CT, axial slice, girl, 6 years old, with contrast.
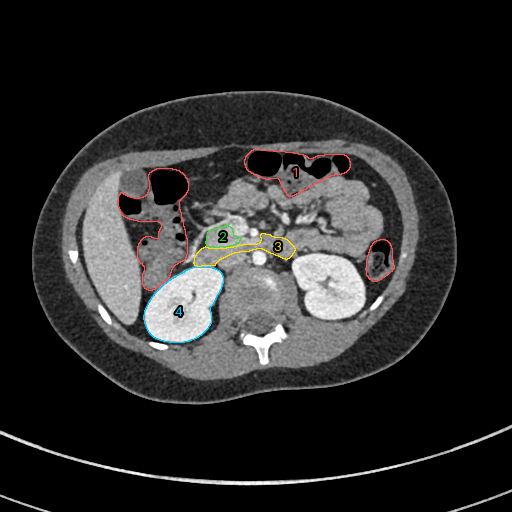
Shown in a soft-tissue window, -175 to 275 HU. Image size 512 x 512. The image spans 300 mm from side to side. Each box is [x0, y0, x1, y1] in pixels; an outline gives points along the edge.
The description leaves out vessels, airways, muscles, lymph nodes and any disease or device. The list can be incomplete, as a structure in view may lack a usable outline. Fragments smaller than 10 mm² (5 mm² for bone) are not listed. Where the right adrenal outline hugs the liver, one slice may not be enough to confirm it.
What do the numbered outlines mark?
1: large bowel
2: pancreas
3: duodenum
4: right kidney
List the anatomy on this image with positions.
- Liver: outline 115,171 118,171 116,205 135,257 140,281 139,307 135,320 130,324 123,322 97,291 88,270 82,243 82,226 90,199 99,183
- Large bowel: outline 156,168 176,169 187,178 188,190 179,201 187,238 187,254 184,260 172,268 163,283 148,290 142,284 144,267 137,258 137,246 145,236 157,238 161,224 123,216 117,200 120,192 135,198 144,196 149,188 148,174; outline 253,149 293,152 309,158 324,154 344,154 349,158 350,167 344,173 326,177 306,189 288,196 277,178 265,179 246,169 245,156; [365, 239, 394, 281]
- Gallbladder: [118, 168, 147, 196]
- Right kidney: outline 192,267 212,267 219,270 223,276 221,289 210,307 210,325 201,335 189,341 169,342 153,337 143,319 148,302 164,283
- Duodenum: outline 261,233 287,239 294,246 294,252 289,258 285,259 261,248 257,248 249,251 232,253 220,259 215,265 197,266 193,263 196,253 205,246 209,248 225,248 242,244 256,244 261,239
- Pancreas: [205, 224, 241, 247]
- Small bowel: outline 332,176 363,183 369,191 368,202 383,216 383,233 372,240 358,257 334,251 311,251 307,247 297,251 295,244 286,236 289,231 301,227 315,228 323,235 344,233 331,224 331,215 324,209 328,199 326,195 290,209 282,209 274,200 263,209 247,210 225,210 217,203 239,181 249,182 264,193 269,185 274,184 291,198
- Vertebral canal: [244, 311, 273, 334]
- Left kidney: outline 309,253 337,255 352,264 365,285 366,299 360,310 353,315 338,319 318,318 308,311 304,303 306,292 298,285 292,262 297,257
- Bone: [69, 250, 77, 262]; [98, 305, 111, 323]; [150, 342, 167, 349]; outline 278,324 281,326 286,336 282,338 281,341 273,342 268,347 268,361 267,363 262,364 260,362 260,358 256,349 252,345 247,345 243,342 244,337 242,334 244,336 247,334 251,334 258,337 263,337 274,331 275,327; [265, 278, 274, 287]; [370, 297, 381, 309]; [402, 253, 405, 257]
- Body surface (skin): outline 241,90 292,92 331,100 377,122 417,152 440,180 451,205 457,247 453,281 441,310 420,341 392,365 361,379 330,387 268,391 214,403 167,403 147,399 122,388 95,369 61,338 49,322 38,299 32,275 32,244 38,217 50,190 68,163 110,125 162,102